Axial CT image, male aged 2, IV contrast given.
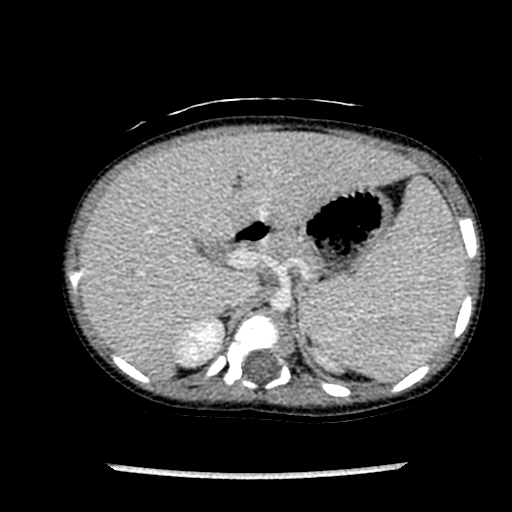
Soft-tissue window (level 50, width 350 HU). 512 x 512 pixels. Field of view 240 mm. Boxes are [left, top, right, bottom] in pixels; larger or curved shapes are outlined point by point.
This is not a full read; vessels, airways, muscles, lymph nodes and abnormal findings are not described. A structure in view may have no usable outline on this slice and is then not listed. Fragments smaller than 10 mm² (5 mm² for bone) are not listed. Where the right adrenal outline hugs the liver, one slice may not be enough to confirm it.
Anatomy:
Spinal canal at [244, 352, 278, 381]. The liver is at outline 272,132 317,133 366,144 396,154 420,170 385,183 351,187 334,193 288,229 254,219 229,233 194,244 194,249 203,258 218,266 257,274 261,286 252,297 219,313 195,317 178,330 171,343 174,367 171,377 158,378 145,373 108,345 86,311 81,238 88,219 116,179 145,158 196,142. Spleen: outline 415,175 424,176 434,185 453,216 464,258 463,288 453,321 432,355 409,372 382,380 357,371 314,342 301,310 306,296 315,287 358,271 395,220 408,183. Stomach at outline 360,188 370,188 382,193 391,204 391,219 352,271 339,276 326,275 304,235 302,223 322,203. Pancreas at outline 284,231 300,236 309,246 316,260 317,276 315,277 308,274 297,264 279,261 261,250 260,247 265,241 276,233. Duodenum at [230, 220, 271, 244]. Left adrenal gland: [298, 320, 308, 343]. The right kidney is at [173, 317, 224, 368]. Left kidney at outline 308,346 315,346 326,353 338,362 344,368 345,371 342,374 335,374 326,371 318,366 312,360 307,350. The bones are at [70, 272, 81, 285]; [114, 357, 147, 381]; [208, 356, 225, 375]; outline 257,315 267,318 275,331 273,333 275,340 268,347 251,349 245,354 240,364 241,375 238,379 229,384 224,379 230,368 227,357 229,348 231,344 237,340 235,336 242,324; [243, 381, 255, 389]; [266, 367, 289, 387]; [323, 384, 349, 396]; [394, 366, 427, 391]; [455, 297, 471, 335]; [459, 219, 476, 256]. Skin surface: outline 231,114 291,114 386,128 428,145 459,175 481,225 485,250 484,291 469,344 449,374 432,390 389,407 332,417 181,409 155,403 130,391 108,375 88,353 68,315 61,283 64,239 82,194 106,165 136,144 183,124.